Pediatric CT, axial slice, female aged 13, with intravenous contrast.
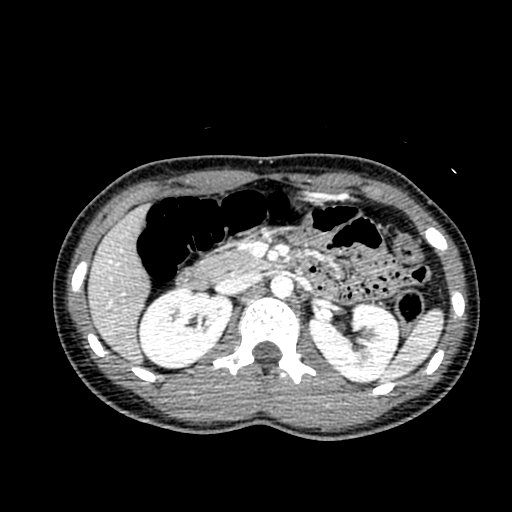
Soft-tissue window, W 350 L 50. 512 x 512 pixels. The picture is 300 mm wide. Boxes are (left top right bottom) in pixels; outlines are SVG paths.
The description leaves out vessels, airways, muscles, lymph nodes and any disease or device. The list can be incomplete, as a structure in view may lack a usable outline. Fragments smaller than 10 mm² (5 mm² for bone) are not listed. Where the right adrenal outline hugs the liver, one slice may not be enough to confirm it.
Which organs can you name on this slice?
Liver, large bowel, right kidney, duodenum, pancreas, vertebral canal, small bowel, left kidney and spleen.
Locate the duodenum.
At (175 267 215 290); (288 251 303 268).
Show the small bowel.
Outline M330 203L358 206L376 223L387 251L404 266H429L432 273L429 282L404 285L388 298L351 304L337 303L318 295L301 267L305 259L309 257L320 263L331 273L333 280L346 278L344 268L334 255L315 247L294 245L282 233L299 226L312 207Z.
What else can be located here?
Liver: outline M147 203L150 205L143 215L134 244L149 281L148 292L136 322V338L143 361L133 362L117 352L100 334L90 310L88 286L94 256L104 237L131 211Z
Large bowel: outline M240 188L281 192L296 200L299 209L285 221L273 220L231 235L218 246L194 255L170 282L159 284L153 281L136 247L144 217L151 206L166 197L195 195L218 198Z; (392 223 423 263); (394 287 424 338)
Right kidney: outline M176 289L206 292L210 296L220 294L231 300L233 308L218 340L195 363L182 368H165L144 354L138 332L146 309L159 297Z
Pancreas: outline M232 249L241 250L247 252L254 258L265 260L270 264V267L262 270L254 268L248 269L218 281L215 274L210 270L201 265H195L209 256Z
Vertebral canal: (252 341 282 363)
Left kidney: outline M359 303L386 310L394 317L399 329L396 349L384 372L377 379L365 383L352 381L339 373L319 350L309 328L312 320L331 324L351 342V351L359 353L370 346L374 334V329L367 325L357 331L352 329L351 309Z
Spleen: outline M435 307L441 308L443 312V326L429 354L419 365L407 374L388 382L378 383L379 379L386 372L416 325L430 309Z
Bone: (72 262 86 291); (88 334 106 356); (132 367 156 381); outline M262 298L278 300L293 312L298 324L295 348L299 354L298 359L314 370L315 375L303 373L300 381L295 383L279 366L282 357L280 348L269 340L258 342L252 348L253 361L241 366L234 374L225 366L214 367V360L232 354L240 345V326L245 311L252 300Z; (373 383 394 394); (425 228 446 249); (426 350 443 373); (452 292 464 316)
Body surface (skin): outline M298 153L350 154L386 164L414 182L461 231L477 273L479 328L471 356L450 391L431 408L401 425L338 440L301 437L263 424L219 429L163 428L127 417L101 401L69 363L56 332L52 310L56 259L62 241L79 212L121 174L153 160L200 154L274 157Z